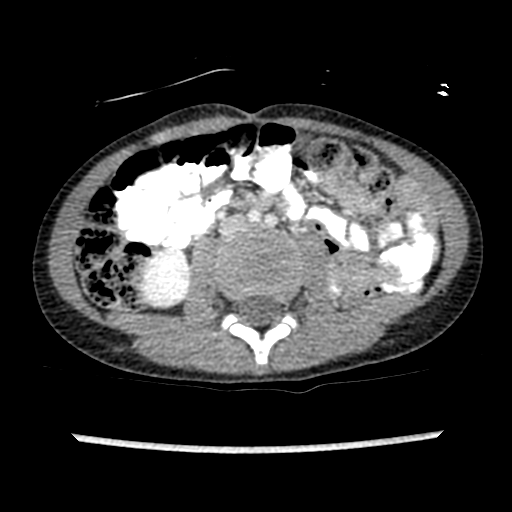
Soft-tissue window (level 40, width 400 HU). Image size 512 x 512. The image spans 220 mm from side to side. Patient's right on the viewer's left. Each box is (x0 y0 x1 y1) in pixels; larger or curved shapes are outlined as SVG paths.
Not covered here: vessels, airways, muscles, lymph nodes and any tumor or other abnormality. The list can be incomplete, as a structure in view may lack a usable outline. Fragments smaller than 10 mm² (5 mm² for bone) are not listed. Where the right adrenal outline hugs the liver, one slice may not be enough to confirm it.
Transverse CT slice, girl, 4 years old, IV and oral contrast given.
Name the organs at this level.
Large intestine, small intestine and right kidney.
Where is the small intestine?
Outline M260 121L292 126L298 138L288 154L289 165L297 171L316 176L324 191L357 217L374 224H385L412 209L439 216L437 259L421 289L408 295L388 291L380 283L371 259L334 235L321 220L296 221L271 207L219 214L186 247H154L126 232L118 198L109 178L128 156L156 142Z.
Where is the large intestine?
Outline M104 182L116 194L113 206L117 214L115 224L123 231L125 239L145 242L154 249L139 268L136 278V291L146 304L141 311H118L96 305L86 298L76 279V237L90 198Z; outline M317 135L343 138L367 148L422 187L435 208L423 210L408 207L387 220L363 218L328 190L320 173L299 169L292 164V157Z; outline M312 218H316L334 234L342 242L347 252L348 265L346 288L344 297L339 303L331 301L329 296L326 256L319 241L307 226L308 220Z; (359 281 383 302).
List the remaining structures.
- Right kidney: outline M167 247H178L183 252L190 272L189 286L185 297L179 303L168 308H156L147 303L141 296L138 282L142 269L148 259L158 250Z
- Bones: outline M229 315H233L237 319L235 322L236 323H239L254 330L260 340H263L266 333L280 324L286 316L291 317L295 321V326H291L290 331L286 336L278 339L272 344L267 354L266 362L260 364L256 361V355L253 348L244 339L234 335L229 330L228 326L226 328L223 327L222 323Z
- Skin surface: outline M290 103L331 108L397 134L435 156L461 182L479 219L482 263L473 294L455 321L429 343L400 357L297 382L219 384L159 379L109 367L67 342L49 323L38 302L33 281V257L46 211L72 174L109 144L182 108L222 104L255 112Z